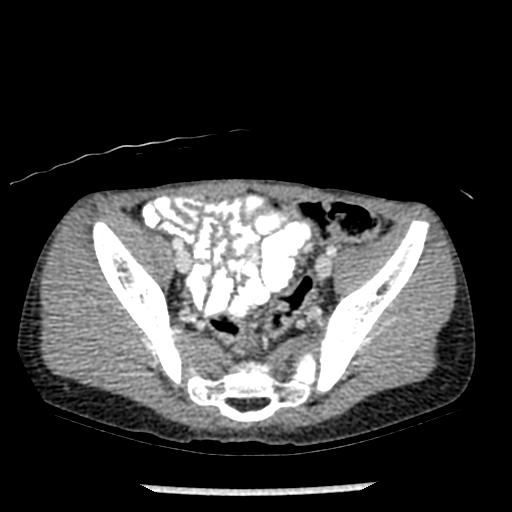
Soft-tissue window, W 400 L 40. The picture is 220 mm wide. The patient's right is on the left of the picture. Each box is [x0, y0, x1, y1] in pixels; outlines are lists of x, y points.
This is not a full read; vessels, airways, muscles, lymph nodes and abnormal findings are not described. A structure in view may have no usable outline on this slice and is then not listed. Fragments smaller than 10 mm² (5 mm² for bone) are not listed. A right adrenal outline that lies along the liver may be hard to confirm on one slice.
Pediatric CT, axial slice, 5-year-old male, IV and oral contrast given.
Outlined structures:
Small intestine: outline 247,192 264,196 268,207 306,222 313,239 300,248 287,287 276,290 264,309 246,319 227,310 202,315 183,285 192,273 192,251 183,238 165,235 149,227 142,219 141,208 158,195 214,201
Large intestine: [206, 314, 248, 346]; outline 310,271 313,272 315,280 314,292 308,299 303,309 289,324 285,332 275,339 271,338 266,330 264,321 273,309 274,296 279,292 292,289 295,286 296,281; outline 296,199 338,199 356,202 384,216 386,222 376,237 364,242 349,245 341,245 334,241 321,242 306,219 286,213 269,201
Bones: outline 98,222 104,223 110,229 159,286 166,304 169,327 173,331 177,330 171,336 181,362 179,383 166,373 158,355 146,344 151,341 107,282 94,247 93,230; outline 308,354 315,363 315,369 314,379 308,384 309,393 305,400 294,406 280,407 266,418 252,421 232,419 222,414 216,405 202,405 190,397 188,381 192,377 198,376 204,380 218,382 204,387 207,390 206,398 209,400 213,394 222,394 226,390 225,383 220,380 241,369 248,373 252,369 249,364 252,363 255,366 267,368 264,373 277,383 271,385 272,391 277,395 277,401 287,402 289,388 284,384 294,379 300,362 with a hole 252,395 268,396 272,401 261,410 245,413 240,413 223,402 227,396; outline 413,221 423,221 428,226 411,275 378,316 365,335 369,339 354,352 340,377 329,389 319,390 321,347 329,319 342,299 359,289 385,265
Skin surface: outline 218,178 283,180 347,194 416,202 432,210 445,226 459,257 473,313 474,363 462,392 437,410 383,429 323,444 289,447 174,442 104,425 52,404 41,393 25,365 18,332 32,272 55,226 75,203 95,192